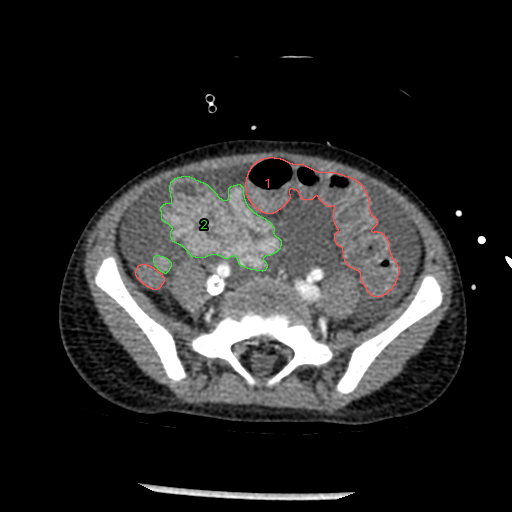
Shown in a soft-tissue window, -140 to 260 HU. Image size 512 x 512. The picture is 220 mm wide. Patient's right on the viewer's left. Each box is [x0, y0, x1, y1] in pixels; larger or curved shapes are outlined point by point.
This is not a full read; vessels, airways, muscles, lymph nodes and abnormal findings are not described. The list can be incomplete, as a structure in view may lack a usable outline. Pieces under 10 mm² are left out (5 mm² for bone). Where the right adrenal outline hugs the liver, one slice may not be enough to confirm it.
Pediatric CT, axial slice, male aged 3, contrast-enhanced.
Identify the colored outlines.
1: large intestine
2: small intestine
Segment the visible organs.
- Small intestine: [153, 255, 171, 273]; outline 181,176 207,184 223,200 228,198 230,186 240,184 243,187 247,205 272,224 274,234 281,240 280,248 263,258 267,264 265,270 244,267 233,255 228,258 216,254 191,256 172,241 172,228 161,219 160,207 171,202 170,182; 13.6 cm²
- Large intestine: [135, 264, 164, 289]; outline 268,157 303,164 319,172 342,174 362,185 370,212 377,219 371,230 381,232 387,238 390,253 399,269 390,290 381,296 371,295 362,283 360,273 346,264 342,248 334,240 338,230 333,221 332,205 327,206 316,195 312,199 302,199 292,188 289,200 273,213 262,212 250,202 245,187 248,171 255,162; 16.2 cm²
- Bones: outline 110,257 113,258 119,276 132,299 145,314 164,328 172,337 176,356 185,375 180,379 173,380 168,376 157,351 143,330 129,313 95,282 103,261; outline 249,314 264,319 277,315 284,316 289,327 304,326 314,341 328,348 331,357 320,364 297,365 278,381 269,383 290,362 295,353 290,346 270,334 252,335 230,346 231,352 253,380 253,383 250,383 227,360 208,357 194,349 192,343 195,339 212,333 226,318 239,322; outline 427,276 431,276 439,286 441,292 440,303 391,340 373,359 351,391 346,393 339,391 337,386 348,369 355,349 386,330 404,313
- Skin surface: outline 239,139 318,142 358,154 405,184 441,224 463,283 466,339 461,362 452,381 431,404 410,415 361,425 242,423 187,415 135,413 102,398 78,374 60,334 59,300 68,262 88,221 116,190 147,168 200,146